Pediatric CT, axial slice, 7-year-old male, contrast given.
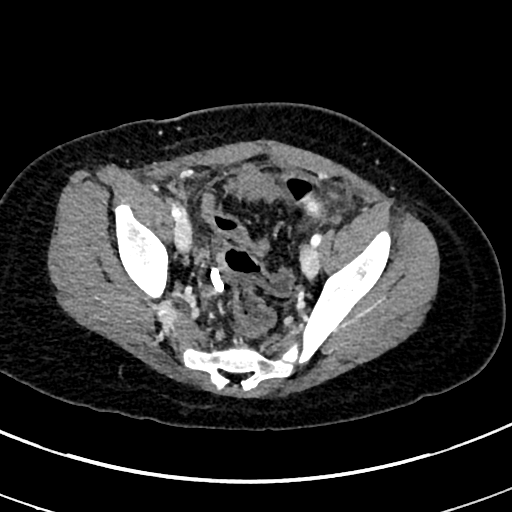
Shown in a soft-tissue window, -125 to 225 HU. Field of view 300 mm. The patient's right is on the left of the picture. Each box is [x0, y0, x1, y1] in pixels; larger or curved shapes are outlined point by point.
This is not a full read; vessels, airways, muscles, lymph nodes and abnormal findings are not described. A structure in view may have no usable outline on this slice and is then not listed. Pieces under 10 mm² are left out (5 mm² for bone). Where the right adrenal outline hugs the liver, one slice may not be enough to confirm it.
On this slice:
| Organ or tissue | Where |
|---|---|
| Small bowel | [224, 161, 282, 202]; [301, 187, 345, 225] |
| Large bowel | outline 206,191 217,196 217,207 221,212 236,216 243,222 253,242 263,236 268,238 271,250 262,259 268,272 273,273 285,266 295,275 295,288 288,297 276,297 257,285 253,288 277,314 275,326 257,337 247,339 235,328 230,285 213,259 213,231 200,211 201,197; [280, 169, 317, 206] |
| Bone | outline 120,205 127,205 134,218 147,228 165,248 167,254 166,281 162,292 157,297 145,292 130,277 122,263 116,234 115,212 115,209; outline 188,349 206,354 234,349 246,349 257,353 270,362 280,360 286,364 291,364 291,370 288,375 260,380 254,387 245,390 241,383 255,373 253,370 229,371 218,367 216,369 218,374 228,381 219,388 212,381 209,372 186,365 184,353; [283, 346, 297, 361]; outline 383,231 389,236 390,244 379,277 314,352 305,361 300,362 304,348 304,330 326,281 355,259 |
| Body surface (skin) | outline 250,101 302,102 346,114 410,157 466,209 493,248 505,294 503,334 486,365 461,385 394,411 356,421 286,431 189,429 132,419 54,401 1,375 1,192 42,153 78,136 136,120 169,118 200,108 |